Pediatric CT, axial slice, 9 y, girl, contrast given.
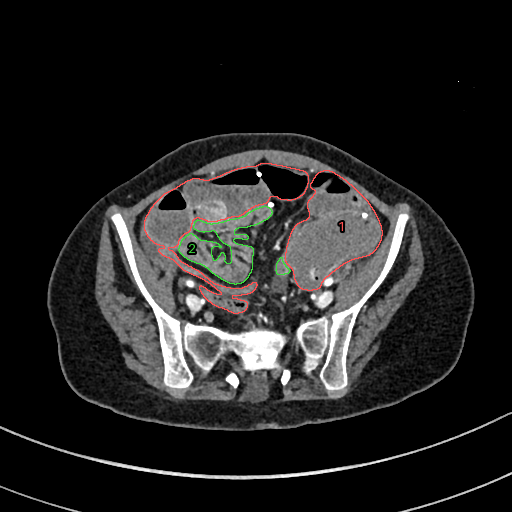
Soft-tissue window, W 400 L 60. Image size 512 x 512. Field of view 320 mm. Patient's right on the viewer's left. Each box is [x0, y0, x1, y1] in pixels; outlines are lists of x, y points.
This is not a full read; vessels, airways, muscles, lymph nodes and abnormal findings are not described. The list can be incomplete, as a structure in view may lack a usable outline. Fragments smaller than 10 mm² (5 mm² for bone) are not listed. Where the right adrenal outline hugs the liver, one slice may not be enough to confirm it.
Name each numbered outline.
1: large bowel
2: small bowel
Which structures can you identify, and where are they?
- Small bowel: outline 262,206 267,206 272,211 267,219 247,227 239,227 234,231 235,234 248,236 247,239 235,238 233,240 236,243 253,248 252,269 243,282 229,283 179,252 181,240 192,233 201,240 218,243 221,247 214,246 211,249 213,259 215,260 223,252 224,260 229,263 231,261 230,247 223,243 213,230 203,232 194,229 194,222 197,219 211,224 222,222 244,216; [275, 257, 290, 274]; area 13.8 cm²
- Large bowel: outline 260,163 305,171 308,183 304,193 291,200 271,196 266,203 256,205 239,216 217,221 197,217 178,244 168,248 182,262 216,284 241,288 256,282 252,292 232,296 247,302 244,311 233,313 208,301 199,286 220,294 218,290 158,251 164,247 147,236 144,220 164,193 187,180 208,180; outline 323,170 345,179 368,201 379,220 382,235 372,253 344,263 327,276 319,288 307,290 297,285 293,271 285,261 285,252 292,229 309,216 307,202 315,192 310,183; area 60.6 cm²
- Bone: outline 115,214 119,214 124,221 131,242 136,268 144,287 157,305 179,322 182,354 192,376 191,381 186,387 172,387 164,381 164,358 158,322 152,307 140,290 132,273 122,241 112,219 112,216; outline 322,318 327,321 327,342 323,352 315,360 316,365 308,371 306,363 310,358 299,345 282,345 275,358 276,366 256,369 247,369 241,355 234,350 218,363 204,369 185,348 184,329 187,324 209,326 232,335 252,331 277,331 296,338 302,324; [226, 373, 238, 387]; [281, 370, 289, 384]; outline 400,214 406,214 407,219 403,227 401,242 395,259 380,284 360,307 351,328 345,355 347,382 338,389 328,389 323,384 320,374 330,348 332,316 356,304 379,277 389,253
- Body surface (skin): outline 237,132 288,132 327,142 407,188 439,216 461,247 474,286 473,310 463,347 454,366 440,381 400,403 358,417 255,433 215,433 129,419 92,405 72,389 60,366 47,308 50,275 68,236 101,198 169,152 194,140